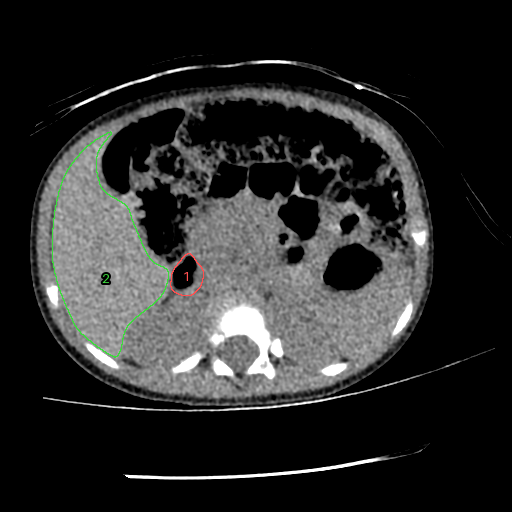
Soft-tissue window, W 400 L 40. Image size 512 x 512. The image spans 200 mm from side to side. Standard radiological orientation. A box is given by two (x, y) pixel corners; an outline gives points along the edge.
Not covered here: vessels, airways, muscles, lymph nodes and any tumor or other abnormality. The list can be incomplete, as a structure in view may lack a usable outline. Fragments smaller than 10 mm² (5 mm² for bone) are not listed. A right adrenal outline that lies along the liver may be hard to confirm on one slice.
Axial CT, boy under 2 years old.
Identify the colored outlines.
1: duodenum
2: liver
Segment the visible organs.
Liver: outline (110, 131) (96, 157) (99, 183) (108, 194) (127, 206) (147, 254) (168, 271) (163, 293) (127, 326) (121, 349) (115, 357) (93, 344) (74, 325) (60, 293) (52, 262) (53, 218) (62, 179) (79, 153)
Small bowel: outline (169, 106) (183, 106) (187, 109) (173, 139) (150, 155) (147, 160) (148, 171) (130, 186) (124, 199) (111, 193) (102, 184) (98, 170) (101, 149) (126, 121); outline (223, 162) (238, 167) (268, 162) (289, 163) (298, 168) (311, 165) (319, 172) (335, 169) (339, 183) (349, 190) (350, 199) (367, 220) (368, 232) (361, 238) (341, 241) (326, 251) (319, 269) (319, 290) (315, 295) (304, 297) (290, 288) (288, 271) (247, 210) (230, 203) (206, 208) (214, 174)
Right kidney: outline (156, 307) (177, 307) (189, 310) (194, 315) (199, 330) (194, 349) (180, 362) (166, 369) (139, 367) (127, 357) (124, 351) (124, 340) (130, 326) (147, 311)
Large bowel: outline (222, 95) (244, 95) (318, 108) (352, 122) (375, 139) (395, 161) (403, 179) (412, 240) (412, 268) (381, 273) (369, 286) (356, 293) (339, 294) (325, 288) (320, 276) (328, 253) (345, 242) (364, 240) (370, 234) (370, 223) (352, 198) (351, 189) (340, 181) (336, 167) (320, 170) (312, 162) (299, 165) (288, 160) (234, 164) (222, 159) (211, 177) (203, 213) (188, 239) (189, 249) (171, 267) (155, 261) (130, 208) (130, 191) (150, 173) (152, 156) (174, 141) (190, 110) (203, 100)
Duodenum: (170, 253)-(203, 295)
Pancreas: outline (221, 206) (238, 208) (253, 219) (259, 234) (289, 278) (285, 288) (277, 290) (270, 286) (253, 262) (240, 252) (230, 255) (215, 271) (206, 270) (197, 260) (190, 247) (190, 240) (203, 217)
Vertebral canal: (220, 336)-(258, 372)
Left kidney: outline (274, 297) (289, 300) (313, 315) (321, 328) (324, 340) (338, 357) (336, 362) (320, 367) (310, 366) (298, 360) (282, 345) (272, 329) (269, 317) (269, 304)
Spleen: outline (387, 273) (404, 273) (410, 278) (408, 298) (399, 317) (373, 351) (356, 358) (341, 355) (326, 339) (323, 327) (326, 308) (334, 302) (367, 290)
Bone: (47, 285)-(57, 305); (86, 344)-(117, 367); (173, 353)-(200, 372); outline (243, 304) (258, 311) (263, 319) (264, 328) (269, 334) (269, 339) (271, 341) (277, 339) (281, 345) (283, 352) (280, 356) (275, 355) (269, 347) (267, 348) (267, 358) (274, 371) (274, 375) (271, 378) (264, 373) (248, 373) (249, 367) (259, 356) (260, 349) (247, 335) (235, 334) (225, 336) (223, 340) (217, 344) (211, 340) (211, 337) (215, 333) (218, 335) (224, 334) (218, 327) (224, 313); (213, 359)-(232, 375); (322, 363)-(346, 375); (393, 303)-(412, 334); (412, 231)-(425, 245)
Body surface (skin): outline (250, 80) (285, 80) (352, 96) (384, 118) (403, 139) (421, 177) (433, 232) (433, 271) (423, 310) (407, 340) (384, 365) (328, 399) (271, 409) (210, 411) (133, 397) (83, 369) (60, 346) (44, 320) (30, 269) (30, 226) (38, 187) (60, 149) (85, 124) (103, 112) (142, 96) (188, 84)